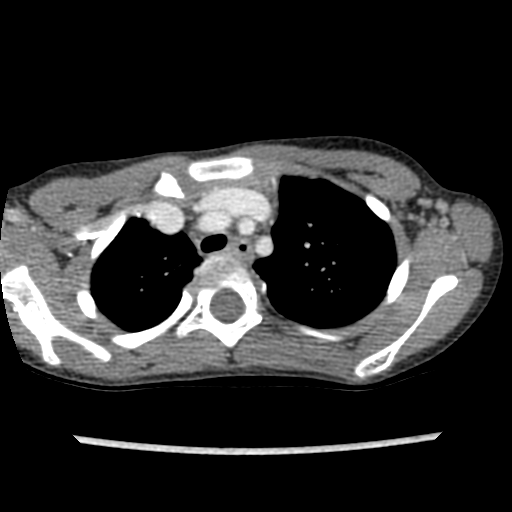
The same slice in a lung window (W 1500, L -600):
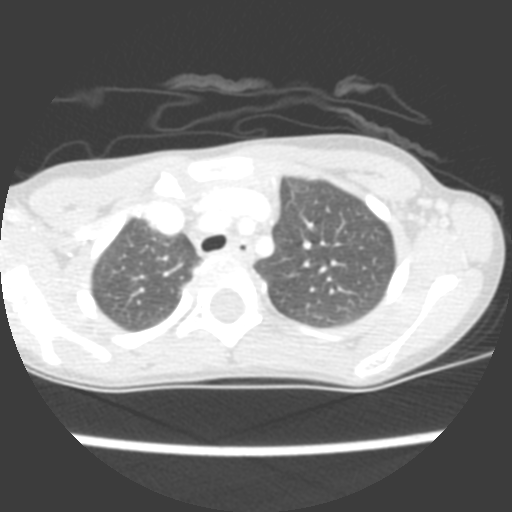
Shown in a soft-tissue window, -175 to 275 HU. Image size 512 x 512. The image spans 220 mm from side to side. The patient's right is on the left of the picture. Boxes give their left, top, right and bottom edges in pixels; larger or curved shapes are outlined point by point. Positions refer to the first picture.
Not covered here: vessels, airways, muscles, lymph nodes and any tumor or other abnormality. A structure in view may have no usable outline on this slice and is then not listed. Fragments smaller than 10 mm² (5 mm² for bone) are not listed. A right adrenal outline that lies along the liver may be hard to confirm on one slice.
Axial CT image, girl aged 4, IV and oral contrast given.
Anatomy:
Right lung at outline (133, 219) (143, 221) (166, 237) (184, 235) (197, 256) (174, 309) (153, 325) (137, 330) (121, 326) (104, 313) (92, 289) (96, 264). The thymus is at outline (262, 170) (270, 171) (275, 177) (275, 198) (269, 198) (255, 189) (245, 187) (216, 188) (201, 195) (188, 196) (182, 191) (177, 181) (177, 176) (181, 172) (185, 172) (192, 179) (204, 183) (217, 179) (234, 180) (254, 171). Spinal canal at left=210, top=288, right=243, bottom=323. The esophagus is at left=229, top=237, right=254, bottom=261. Left lung at outline (287, 178) (322, 180) (332, 184) (362, 201) (390, 231) (395, 255) (393, 271) (380, 300) (356, 319) (331, 326) (311, 325) (284, 315) (270, 299) (268, 285) (255, 266) (274, 251) (272, 230) (280, 216) (280, 187). Bones: outline (21, 265) (27, 268) (28, 275) (54, 318) (78, 336) (102, 347) (110, 355) (109, 359) (104, 361) (80, 343) (61, 335) (53, 336) (50, 341) (59, 362) (53, 364) (44, 359) (39, 341) (22, 323) (18, 313) (13, 308) (13, 303) (4, 297) (3, 277); left=77, top=290, right=96, bottom=318; outline (120, 217) (122, 217) (124, 220) (121, 227) (107, 245) (93, 258) (91, 256) (91, 251) (97, 241); outline (185, 290) (192, 298) (190, 306) (174, 323) (163, 332) (133, 348) (124, 347) (113, 341) (113, 338) (117, 335) (141, 332) (158, 326) (164, 322) (170, 317) (179, 305); left=155, top=172, right=184, bottom=198; outline (239, 268) (243, 270) (255, 289) (255, 310) (261, 316) (261, 320) (248, 329) (231, 346) (226, 345) (211, 332) (202, 328) (193, 329) (185, 335) (178, 335) (178, 327) (196, 307) (198, 303) (197, 296) (202, 289) (216, 289) (210, 299) (209, 311) (221, 323) (231, 324) (245, 313) (246, 305) (242, 297) (230, 286) (221, 286) (219, 284) (221, 280) (226, 278) (224, 275) (228, 276); left=188, top=157, right=252, bottom=181; left=261, top=283, right=265, bottom=292; left=303, top=329, right=336, bottom=339; outline (445, 275) (455, 276) (458, 282) (452, 289) (447, 291) (435, 301) (423, 319) (398, 348) (391, 362) (376, 375) (366, 377) (358, 375) (355, 371) (359, 360) (366, 356) (375, 354) (402, 336) (418, 318) (432, 284) (439, 277); left=366, top=196, right=389, bottom=220; left=387, top=260, right=408, bottom=302. Skin surface: outline (330, 135) (373, 139) (401, 150) (442, 184) (482, 201) (497, 222) (502, 241) (502, 261) (495, 288) (476, 320) (437, 356) (399, 375) (366, 385) (304, 379) (235, 378) (155, 383) (123, 389) (59, 381) (35, 369) (22, 356) (1, 306) (4, 300) (0, 283) (1, 207) (19, 185) (47, 170) (75, 162) (199, 150) (253, 140).